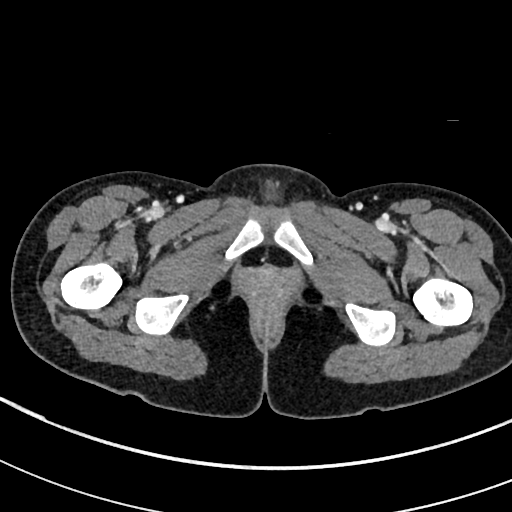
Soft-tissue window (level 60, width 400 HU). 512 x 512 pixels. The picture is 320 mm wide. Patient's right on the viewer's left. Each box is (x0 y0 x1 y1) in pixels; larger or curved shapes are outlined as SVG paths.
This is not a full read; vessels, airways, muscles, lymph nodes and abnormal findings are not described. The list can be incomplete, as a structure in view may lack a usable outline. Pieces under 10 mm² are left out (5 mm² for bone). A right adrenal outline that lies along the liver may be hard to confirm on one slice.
Axial CT, 16-year-old female, contrast given.
Anatomy:
| Organ or tissue | Where |
|---|---|
| Upper right femur | (61 263 122 309) |
| Upper left femur | (412 278 472 325) |
| Remaining bones | (135 294 188 334); outline M249 220H253L259 225L260 231L263 235L262 240L239 255L231 259H228L225 254L226 251Z; outline M287 221L292 224L304 245L311 254L312 262L310 264L302 262L275 240L274 236L277 230L282 223Z; (345 303 395 345) |
| Body surface (skin) | outline M247 164H281L298 168L338 193L390 182L427 184L466 196L484 208L511 236L510 367L454 393L390 411L374 410L337 419H294L264 406L242 417H205L162 409L91 385L49 365L26 344L16 326L10 301L12 264L24 231L55 194L88 178L126 170L151 172L203 185Z |